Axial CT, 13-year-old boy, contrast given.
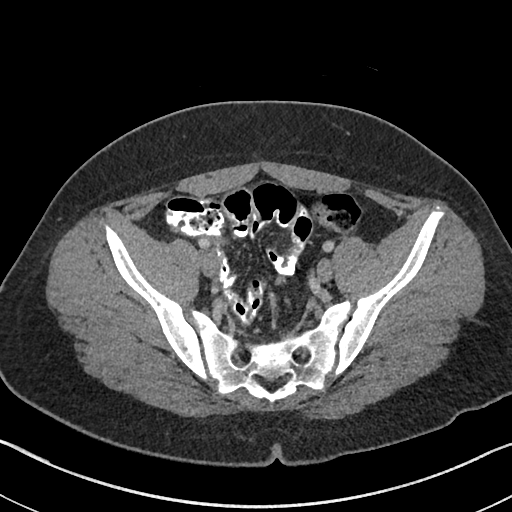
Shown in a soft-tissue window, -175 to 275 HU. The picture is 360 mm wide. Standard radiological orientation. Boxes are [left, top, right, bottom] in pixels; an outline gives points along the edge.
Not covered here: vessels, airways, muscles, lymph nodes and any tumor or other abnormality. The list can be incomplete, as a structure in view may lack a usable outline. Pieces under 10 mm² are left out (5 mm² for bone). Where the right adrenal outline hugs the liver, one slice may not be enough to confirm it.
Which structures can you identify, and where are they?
Large intestine: [164, 194, 230, 246]; [311, 192, 362, 235]. The small intestine is at outline 218,247 222,248 229,269 237,270 237,277 232,287 242,297 246,297 245,286 252,276 261,276 265,278 268,283 268,288 263,295 261,309 250,327 243,327 238,322 221,295 222,285 218,280 220,264 216,252 216,248; outline 260,180 274,180 285,185 308,209 313,220 314,228 297,258 293,276 278,274 265,251 274,242 289,246 291,234 288,229 271,221 259,230 253,241 248,237 244,243 232,239 228,233 221,196. Bones at outline 107,228 110,228 118,236 142,277 155,290 181,308 184,319 197,336 205,370 204,377 198,375 179,357 162,330 158,316 150,303 119,272 106,238; outline 343,302 349,303 349,310 337,327 333,364 324,374 323,385 319,389 299,383 292,393 272,401 253,395 242,385 226,393 219,390 219,380 210,373 205,358 194,312 204,314 222,334 233,340 235,346 229,359 235,366 244,366 252,360 256,347 298,338 314,330 330,307 with a hole 300,345 306,345 311,351 312,358 307,364 297,363 291,358 291,352 with a hole 286,371 291,372 293,378 272,394 253,383 249,377 258,373 274,379; outline 433,212 441,212 442,215 437,222 421,266 415,275 383,305 360,350 351,362 338,373 336,368 340,359 339,341 357,308 358,301 375,293 396,276 410,254 424,223. Skin surface at outline 238,100 315,102 371,114 414,137 469,181 511,246 509,396 469,411 435,431 324,463 220,467 162,459 104,443 30,407 1,382 1,279 63,184 102,148 147,122 193,106.